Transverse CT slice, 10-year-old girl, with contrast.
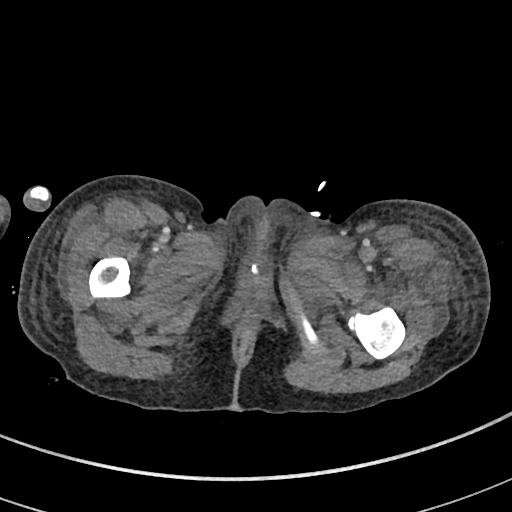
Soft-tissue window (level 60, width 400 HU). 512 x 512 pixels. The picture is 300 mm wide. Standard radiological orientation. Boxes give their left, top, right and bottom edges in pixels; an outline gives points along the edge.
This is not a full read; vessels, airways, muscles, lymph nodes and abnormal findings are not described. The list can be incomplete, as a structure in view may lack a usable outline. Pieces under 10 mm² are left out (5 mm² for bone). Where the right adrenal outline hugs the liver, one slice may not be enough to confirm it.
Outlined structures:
| Label | Position |
|---|---|
| Right proximal femur | left=88, top=256, right=131, bottom=298 |
| Left proximal femur | left=348, top=306, right=406, bottom=360 |
| Other bones | left=31, top=189, right=47, bottom=199; left=304, top=322, right=315, bottom=341 |
| Outer skin contour | left=1, top=197, right=11, bottom=234; outline (121, 174) (148, 176) (186, 190) (199, 202) (202, 208) (200, 216) (206, 223) (214, 222) (245, 197) (289, 200) (299, 205) (308, 216) (329, 218) (337, 225) (358, 208) (379, 200) (410, 199) (440, 206) (468, 226) (485, 257) (490, 301) (479, 345) (466, 362) (428, 388) (352, 413) (172, 411) (145, 409) (94, 395) (65, 378) (56, 362) (29, 339) (21, 326) (18, 284) (28, 246) (40, 222) (38, 214) (26, 204) (25, 197) (33, 188) (42, 188) (59, 198) (92, 180) |